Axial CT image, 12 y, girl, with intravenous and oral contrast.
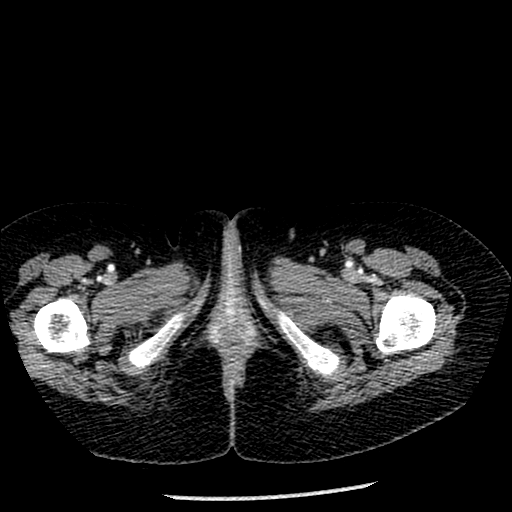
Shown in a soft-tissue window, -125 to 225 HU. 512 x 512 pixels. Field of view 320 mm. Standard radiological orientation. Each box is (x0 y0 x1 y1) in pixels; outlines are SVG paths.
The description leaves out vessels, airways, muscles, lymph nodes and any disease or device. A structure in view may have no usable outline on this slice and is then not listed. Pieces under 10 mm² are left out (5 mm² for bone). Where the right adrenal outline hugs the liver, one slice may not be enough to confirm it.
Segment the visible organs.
| Label | Position |
|---|---|
| Right proximal femur | outline M64 299L71 300L76 306L86 323V338L90 342L86 346L67 351L51 350L46 348L40 341L34 320L41 308Z |
| Left proximal femur | outline M395 297H413L426 300L431 304L434 311V326L430 338L423 345L389 351H382L378 348L377 338L382 314L388 301Z |
| Other bones | outline M178 315H180L181 319L179 320L177 331L173 339L165 347L160 349L158 355L149 363L143 366H137L133 363L129 358L130 353L153 337L166 324L167 320L173 316Z; outline M282 314L287 317L309 339L319 346L327 349L337 357V365L332 371L325 374L318 369L312 368L309 365L308 360L288 338L283 330L280 323V316Z |
| Skin surface | outline M70 202H116L137 206L152 213L172 230L194 212L206 209L234 213L251 207H265L295 220L312 210L334 204H414L449 218L486 246L510 273V297L491 354L464 402L445 418L398 441L350 457L318 463H260L235 455L185 465L115 461L86 446L48 404L22 359L1 297V229L34 210Z |